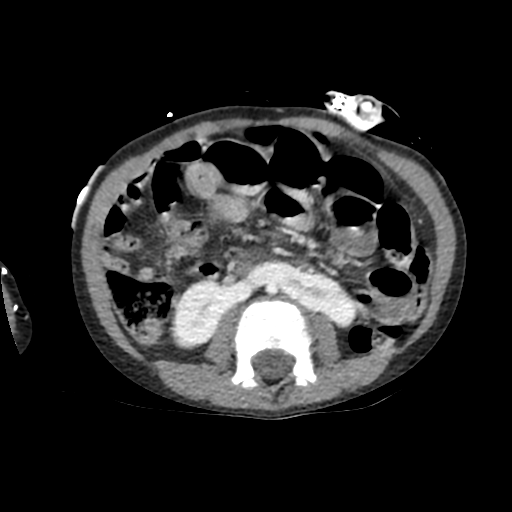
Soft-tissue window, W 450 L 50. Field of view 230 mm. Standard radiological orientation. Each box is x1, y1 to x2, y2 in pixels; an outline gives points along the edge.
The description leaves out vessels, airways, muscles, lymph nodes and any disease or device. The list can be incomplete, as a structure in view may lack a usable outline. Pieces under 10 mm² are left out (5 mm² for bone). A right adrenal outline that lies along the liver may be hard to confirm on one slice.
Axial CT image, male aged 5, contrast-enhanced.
Outlined structures:
Small bowel: outline [193, 137, 232, 138, 256, 148, 263, 158, 266, 177, 271, 184, 310, 195, 313, 226, 304, 231, 293, 229, 256, 208, 243, 221, 213, 224, 203, 247, 195, 252, 176, 245, 168, 238, 156, 215, 151, 193, 144, 188, 141, 205, 128, 211, 124, 228, 139, 239, 140, 246, 130, 252, 113, 252, 127, 263, 129, 271, 106, 267, 100, 251, 101, 227, 121, 187, 153, 156]; x1=139 y1=267 x2=154 y2=279; x1=186 y1=259 x2=221 y2=278; outline [233, 246, 242, 248, 247, 251, 254, 258, 255, 261, 253, 266, 242, 277, 238, 277, 233, 260, 225, 255, 226, 250]; outline [337, 193, 355, 196, 377, 207, 396, 202, 407, 211, 415, 240, 404, 264, 412, 282, 412, 298, 405, 319, 381, 322, 359, 316, 351, 291, 364, 290, 367, 274, 374, 268, 389, 264, 379, 246, 370, 255, 355, 257, 333, 245, 326, 201]. Large bowel: outline [107, 269, 119, 270, 144, 281, 166, 278, 172, 283, 174, 294, 169, 316, 159, 337, 153, 343, 144, 344, 137, 340, 118, 317, 106, 291, 104, 271]; outline [262, 124, 320, 132, 328, 138, 334, 151, 367, 161, 383, 179, 382, 203, 377, 205, 344, 191, 321, 199, 311, 190, 301, 191, 274, 182, 268, 175, 263, 152, 244, 134, 246, 129]; x1=348 y1=324 x2=404 y2=354; outline [419, 244, 428, 253, 431, 260, 431, 267, 424, 307, 418, 317, 412, 321, 409, 321, 408, 319, 412, 308, 416, 285, 414, 279, 407, 269, 406, 264, 414, 248]. Kidneys: outline [272, 261, 283, 262, 302, 272, 321, 274, 336, 282, 355, 306, 353, 320, 341, 327, 325, 314, 304, 306, 275, 283, 268, 282, 228, 308, 207, 341, 193, 348, 175, 344, 171, 331, 174, 312, 180, 297, 190, 285, 203, 280, 231, 285, 259, 264]. Bone at outline [276, 300, 294, 305, 303, 318, 304, 330, 310, 340, 308, 350, 315, 381, 298, 385, 293, 373, 296, 358, 281, 348, 266, 347, 250, 358, 254, 373, 252, 379, 256, 385, 244, 387, 241, 382, 233, 383, 231, 379, 236, 373, 238, 361, 235, 338, 242, 314, 255, 302]. The body surface (skin) is at outline [1, 273, 9, 280, 25, 308, 28, 317, 28, 329, 24, 335, 19, 335, 15, 331, 1, 299, 2, 295, 9, 306, 15, 322, 19, 326, 22, 323, 20, 311, 8, 286, 1, 277]; outline [313, 105, 369, 136, 387, 136, 412, 148, 424, 156, 445, 181, 462, 219, 466, 256, 460, 294, 444, 331, 416, 364, 392, 381, 354, 399, 294, 417, 263, 419, 211, 413, 166, 399, 137, 384, 111, 364, 97, 347, 76, 300, 71, 261, 72, 221, 76, 202, 85, 184, 98, 167, 122, 146, 178, 118, 223, 106, 293, 108].